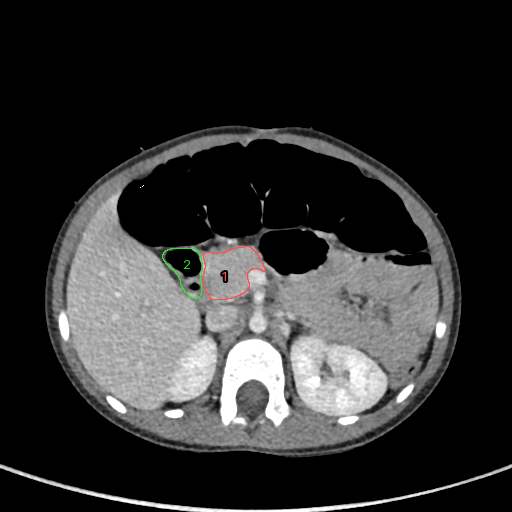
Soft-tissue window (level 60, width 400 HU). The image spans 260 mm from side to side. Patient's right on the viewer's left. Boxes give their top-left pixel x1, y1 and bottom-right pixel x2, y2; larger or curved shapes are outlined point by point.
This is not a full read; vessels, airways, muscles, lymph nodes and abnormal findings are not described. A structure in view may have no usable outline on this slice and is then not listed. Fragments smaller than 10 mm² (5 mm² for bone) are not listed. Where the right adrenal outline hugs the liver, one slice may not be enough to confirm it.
CT, axial slice, girl, 6 years old, contrast given.
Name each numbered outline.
1: pancreas
2: duodenum
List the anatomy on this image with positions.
Liver: outline [114, 194, 114, 216, 120, 229, 160, 260, 180, 291, 195, 305, 200, 320, 197, 336, 171, 370, 163, 387, 163, 401, 154, 409, 131, 406, 106, 391, 84, 365, 70, 328, 68, 284, 74, 257, 91, 219]
Large intestine: outline [252, 137, 286, 140, 353, 161, 397, 192, 424, 233, 427, 247, 414, 253, 357, 252, 345, 248, 330, 235, 300, 226, 260, 231, 240, 238, 217, 237, 196, 245, 153, 248, 124, 230, 118, 220, 116, 205, 119, 192, 127, 182, 158, 162, 178, 154]; outline [415, 358, 419, 358, 420, 363, 414, 375, 398, 388, 390, 388, 390, 376]
Duodenum: x1=162 y1=248 x2=202 y2=298
Right kidney: x1=165 y1=336 x2=216 y2=401
Pancreas: x1=202 y1=246 x2=265 y2=299
Spinal canal: x1=236 y1=380 x2=269 y2=412
Small intestine: outline [290, 229, 311, 230, 335, 240, 343, 249, 355, 254, 410, 256, 428, 253, 435, 269, 438, 303, 433, 328, 423, 351, 389, 372, 363, 349, 317, 335, 286, 309, 274, 274, 259, 253, 256, 241, 262, 234]
Left kidney: outline [301, 336, 312, 336, 327, 345, 350, 346, 361, 351, 385, 374, 387, 384, 383, 395, 369, 407, 349, 415, 327, 415, 310, 408, 296, 389, 290, 356, 292, 343]
Skeleton: x1=59 y1=314 x2=69 y2=338; x1=108 y1=397 x2=124 y2=412; x1=167 y1=410 x2=181 y2=417; outline [245, 340, 266, 342, 281, 359, 283, 396, 288, 412, 278, 424, 266, 415, 269, 392, 266, 386, 257, 379, 249, 379, 237, 389, 236, 415, 243, 421, 226, 424, 222, 420, 221, 395, 226, 361, 230, 351]; x1=340 y1=416 x2=356 y2=424; x1=398 y1=386 x2=411 y2=400; x1=436 y1=323 x2=445 y2=336
Outer skin contour: outline [221, 126, 257, 130, 307, 128, 332, 136, 396, 174, 430, 207, 447, 234, 455, 255, 461, 289, 459, 327, 453, 353, 442, 377, 418, 408, 390, 431, 366, 445, 308, 457, 278, 457, 249, 451, 193, 453, 154, 445, 122, 429, 95, 410, 73, 386, 56, 356, 46, 324, 45, 282, 54, 241, 71, 208, 100, 177, 134, 155, 184, 134]